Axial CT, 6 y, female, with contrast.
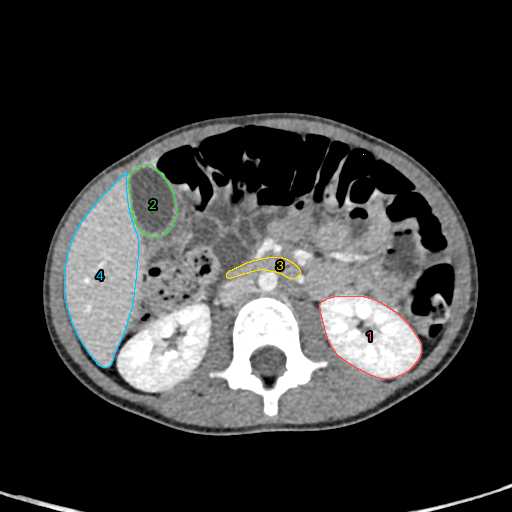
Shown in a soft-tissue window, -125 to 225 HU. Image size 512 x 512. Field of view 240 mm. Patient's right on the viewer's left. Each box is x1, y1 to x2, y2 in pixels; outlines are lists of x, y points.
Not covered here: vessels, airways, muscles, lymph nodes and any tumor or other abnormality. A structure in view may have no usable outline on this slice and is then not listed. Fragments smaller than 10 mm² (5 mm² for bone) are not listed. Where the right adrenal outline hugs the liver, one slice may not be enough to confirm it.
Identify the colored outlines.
1: left kidney
2: gallbladder
3: duodenum
4: liver
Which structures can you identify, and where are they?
[{"structure": "liver", "location": ["outline [125, 173, 129, 212, 138, 237, 136, 280, 124, 333, 111, 364, 102, 367, 89, 354, 72, 325, 64, 298, 64, 271, 76, 228, 98, 199]"], "area": "21.5 cm²"},
{"structure": "gallbladder", "location": ["outline [142, 164, 151, 164, 166, 179, 175, 198, 175, 220, 169, 231, 162, 235, 150, 236, 145, 234, 136, 226, 132, 215, 128, 178, 131, 172]"], "area": "6.0 cm²"},
{"structure": "duodenum", "location": ["outline [267, 257, 282, 257, 291, 261, 299, 268, 300, 274, 296, 278, 289, 278, 274, 271, 259, 269, 230, 278, 226, 277, 226, 273, 229, 270, 246, 262]"], "area": "2.1 cm²"},
{"structure": "small intestine", "location": ["outline [187, 142, 196, 143, 201, 158, 228, 180, 240, 171, 244, 160, 250, 160, 262, 186, 288, 190, 297, 199, 307, 198, 317, 207, 333, 213, 341, 212, 348, 205, 352, 182, 370, 178, 385, 196, 382, 208, 388, 226, 411, 225, 419, 244, 422, 264, 407, 288, 403, 313, 364, 294, 334, 294, 316, 301, 310, 299, 303, 290, 309, 253, 275, 237, 264, 238, 252, 255, 223, 273, 221, 257, 207, 243, 186, 247, 180, 237, 163, 237, 177, 220, 178, 202, 171, 183, 152, 160, 164, 150]"], "area": "46.4 cm²"},
{"structure": "large intestine", "location": ["outline [166, 238, 181, 240, 184, 250, 208, 246, 218, 258, 221, 272, 203, 299, 182, 305, 129, 335, 126, 329, 136, 294, 140, 245]", "outline [248, 123, 324, 134, 367, 148, 405, 174, 427, 197, 446, 232, 455, 270, 451, 310, 438, 338, 432, 341, 424, 338, 405, 312, 408, 290, 423, 266, 416, 231, 410, 223, 395, 227, 388, 224, 384, 212, 386, 196, 369, 176, 352, 181, 346, 206, 333, 212, 316, 205, 306, 196, 296, 197, 284, 187, 263, 185, 258, 179, 256, 164, 250, 159, 244, 159, 239, 170, 229, 179, 203, 158, 198, 145, 203, 137]"], "area": "47.4 cm²"},
{"structure": "right kidney", "location": ["outline [194, 303, 206, 304, 210, 312, 207, 346, 197, 367, 182, 381, 162, 391, 147, 392, 129, 384, 116, 368, 122, 346, 150, 324]"], "area": "12.6 cm²"},
{"structure": "left kidney", "location": ["outline [333, 296, 372, 298, 399, 314, 421, 343, 421, 353, 415, 364, 396, 377, 379, 378, 339, 357, 327, 339, 319, 308, 321, 301]"], "area": "13.4 cm²"},
{"structure": "bones", "location": ["outline [261, 297, 272, 298, 286, 305, 297, 324, 302, 354, 311, 362, 325, 363, 313, 369, 305, 383, 283, 392, 277, 399, 277, 412, 273, 415, 264, 411, 264, 397, 261, 394, 240, 387, 234, 389, 225, 377, 218, 375, 233, 360, 233, 330, 240, 310] with a hole [264, 344, 279, 347, 287, 357, 287, 370, 269, 391, 265, 391, 260, 381, 250, 373, 249, 356, 254, 349]"]},
{"structure": "skin surface", "location": ["outline [282, 113, 332, 120, 381, 140, 420, 164, 447, 192, 467, 227, 477, 266, 475, 314, 463, 344, 436, 377, 408, 397, 367, 419, 332, 429, 198, 434, 157, 423, 101, 398, 65, 365, 52, 342, 44, 314, 46, 257, 66, 209, 102, 170, 168, 132, 201, 121]"]}]